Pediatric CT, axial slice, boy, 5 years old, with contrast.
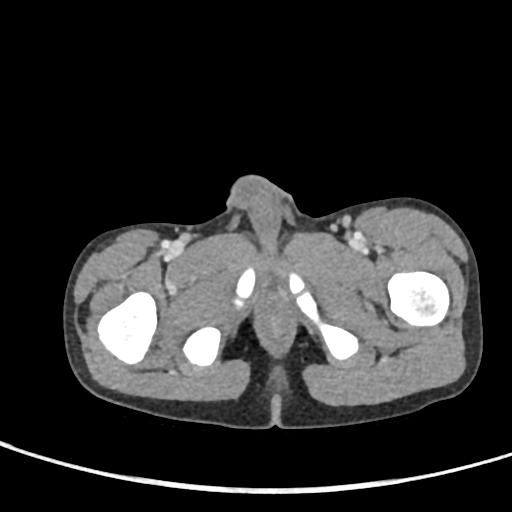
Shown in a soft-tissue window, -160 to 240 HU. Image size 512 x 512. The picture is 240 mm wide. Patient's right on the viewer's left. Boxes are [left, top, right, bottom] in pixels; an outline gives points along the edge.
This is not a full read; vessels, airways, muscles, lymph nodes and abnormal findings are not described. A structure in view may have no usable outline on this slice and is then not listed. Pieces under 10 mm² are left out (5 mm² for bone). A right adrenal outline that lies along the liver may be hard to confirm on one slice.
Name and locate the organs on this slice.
Upper right femur: outline 136,292 146,292 153,298 156,309 156,326 143,356 139,361 130,364 115,357 103,345 97,332 103,315; area 6.7 cm². Upper left femur: outline 404,272 428,272 445,284 449,303 440,321 432,325 415,325 408,323 392,310 388,282 396,273; area 6.0 cm². Remaining bones: [183, 327, 220, 366]; [237, 268, 254, 297]; [290, 274, 304, 293]; [297, 292, 318, 322]; [319, 324, 358, 359]. The body surface (skin) is at outline 246,176 270,181 302,209 313,214 326,214 364,202 396,197 422,200 446,213 467,238 479,277 482,350 479,365 469,384 456,395 407,415 325,431 245,431 177,421 126,409 90,393 72,371 63,331 66,286 81,252 99,235 123,226 152,222 189,224 205,220 220,210 234,184.